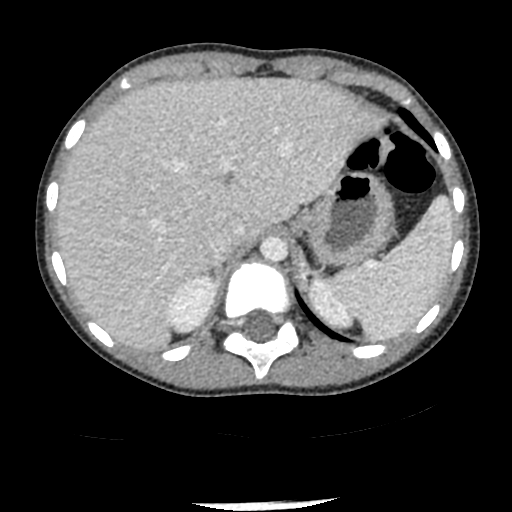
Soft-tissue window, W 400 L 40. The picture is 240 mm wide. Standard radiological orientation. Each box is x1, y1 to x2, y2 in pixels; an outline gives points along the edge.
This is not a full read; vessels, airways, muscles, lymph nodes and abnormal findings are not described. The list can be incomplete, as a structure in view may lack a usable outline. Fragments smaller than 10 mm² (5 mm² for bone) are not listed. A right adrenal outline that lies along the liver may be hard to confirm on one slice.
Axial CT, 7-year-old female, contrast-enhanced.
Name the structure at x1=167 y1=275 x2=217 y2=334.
Right kidney.
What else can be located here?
- Liver: outline [250, 77, 297, 77, 331, 82, 369, 100, 389, 119, 362, 135, 351, 146, 331, 181, 309, 204, 247, 238, 228, 255, 199, 273, 180, 279, 165, 314, 171, 330, 169, 344, 154, 353, 135, 350, 117, 340, 87, 313, 74, 292, 59, 252, 58, 199, 72, 154, 92, 120, 113, 99, 133, 87, 166, 78]; 116.6 cm²
- Right adrenal gland: x1=206 y1=263 x2=222 y2=277
- Spinal canal: x1=242 y1=309 x2=276 y2=340
- Pancreas: x1=292 y1=209 x2=312 y2=239; 1.1 cm²
- Left adrenal gland: outline [297, 244, 303, 250, 306, 260, 310, 267, 313, 270, 317, 270, 320, 274, 320, 277, 312, 275, 310, 273, 305, 276, 307, 281, 306, 291, 302, 289, 297, 270]; 1.1 cm²
- Left kidney: outline [313, 278, 330, 279, 331, 285, 355, 319, 351, 327, 344, 330, 335, 329, 323, 320, 316, 312, 308, 297, 310, 281]; 3.3 cm²
- Stomach: outline [352, 172, 373, 174, 383, 183, 393, 202, 393, 233, 387, 245, 373, 255, 344, 267, 327, 266, 313, 255, 315, 206, 340, 174]; 13.8 cm²
- Left lung: outline [401, 110, 407, 111, 415, 119, 417, 123, 427, 133, 431, 140, 430, 143, 406, 122, 406, 120, 401, 115]
- Spleen: outline [441, 193, 449, 199, 452, 218, 450, 262, 442, 291, 408, 331, 388, 340, 372, 339, 363, 332, 359, 321, 335, 288, 333, 277, 348, 268, 384, 258]; 20.3 cm²
- Large intestine: outline [390, 122, 400, 125, 427, 148, 438, 173, 437, 182, 429, 191, 420, 195, 405, 195, 395, 190, 375, 171, 352, 171, 344, 168, 344, 160, 352, 148, 361, 139]; 9.3 cm²
- Bones: x1=46 y1=182 x2=58 y2=210; x1=51 y1=252 x2=66 y2=284; x1=65 y1=120 x2=84 y2=148; x1=88 y1=322 x2=113 y2=346; x1=121 y1=79 x2=129 y2=88; x1=163 y1=345 x2=189 y2=361; outline [287, 322, 289, 322, 294, 329, 297, 337, 297, 344, 288, 352, 277, 356, 269, 365, 266, 373, 260, 378, 256, 376, 252, 363, 245, 356, 226, 349, 224, 345, 226, 339, 233, 333, 238, 333, 247, 340, 257, 344, 264, 344, 274, 340, 277, 337, 280, 328]; outline [254, 262, 269, 266, 281, 275, 287, 303, 280, 311, 272, 312, 261, 307, 255, 307, 244, 314, 229, 317, 226, 313, 226, 298, 230, 279, 242, 264]; x1=353 y1=345 x2=384 y2=358; x1=415 y1=305 x2=439 y2=332; x1=434 y1=132 x2=450 y2=159; x1=451 y1=241 x2=463 y2=270; x1=453 y1=187 x2=464 y2=212
- Skin surface: outline [198, 42, 261, 49, 320, 48, 365, 58, 404, 79, 447, 129, 461, 152, 475, 192, 479, 220, 477, 264, 469, 293, 455, 321, 433, 347, 412, 363, 379, 381, 336, 394, 184, 395, 157, 387, 113, 365, 83, 342, 64, 319, 44, 284, 36, 254, 36, 202, 50, 152, 77, 109, 119, 68, 155, 50]